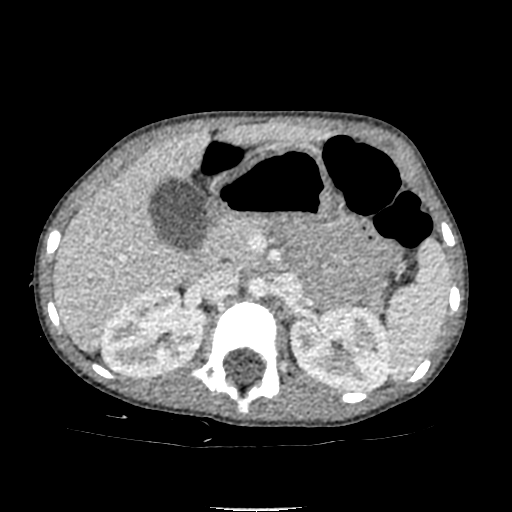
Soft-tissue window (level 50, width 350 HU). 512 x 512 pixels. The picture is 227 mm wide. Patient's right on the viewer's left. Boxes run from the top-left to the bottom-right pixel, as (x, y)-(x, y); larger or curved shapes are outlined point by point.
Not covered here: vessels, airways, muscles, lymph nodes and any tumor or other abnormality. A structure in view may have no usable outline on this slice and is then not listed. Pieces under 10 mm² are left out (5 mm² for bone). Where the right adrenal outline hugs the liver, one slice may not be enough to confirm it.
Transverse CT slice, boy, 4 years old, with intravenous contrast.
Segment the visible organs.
- Spinal canal: (223, 348)-(264, 383)
- Liver: outline (200, 131) (209, 137) (195, 168) (188, 174) (168, 174) (158, 178) (144, 200) (145, 216) (153, 233) (185, 259) (179, 281) (171, 287) (128, 299) (106, 320) (97, 348) (93, 351) (82, 349) (64, 327) (54, 293) (56, 256) (68, 226) (99, 190) (149, 149) (175, 136); (219, 123)-(333, 142)
- Gallbladder: outline (168, 176) (178, 176) (191, 181) (205, 199) (209, 229) (203, 247) (197, 252) (185, 252) (171, 246) (157, 234) (149, 221) (146, 209) (148, 193) (156, 182)
- Spleen: outline (428, 239) (434, 239) (441, 246) (447, 262) (448, 291) (443, 320) (433, 344) (420, 363) (406, 377) (393, 380) (390, 376) (391, 350) (385, 311) (391, 298) (416, 279) (417, 255)
- Stomach: outline (290, 147) (308, 150) (321, 165) (333, 202) (328, 215) (322, 218) (298, 214) (244, 215) (233, 213) (221, 204) (217, 189) (223, 180) (263, 154)
- Pancreas: (209, 214)-(265, 268); (362, 290)-(384, 313)
- Duodenum: outline (207, 246) (210, 246) (213, 249) (213, 261) (211, 265) (191, 285) (186, 287) (182, 283) (182, 279) (186, 270) (187, 258) (191, 255) (197, 254); (208, 196)-(222, 223)
- Small intestine: outline (336, 210) (343, 210) (364, 221) (378, 239) (400, 248) (403, 255) (390, 272) (385, 286) (372, 290) (355, 302) (322, 308) (305, 294) (301, 282) (282, 263) (280, 251) (268, 242) (266, 230) (272, 217) (323, 220)
- Large intestine: (198, 139)-(247, 178); outline (337, 133) (349, 134) (388, 152) (404, 182) (423, 198) (424, 206) (435, 221) (435, 228) (432, 235) (415, 249) (406, 250) (381, 239) (366, 220) (352, 214) (342, 203) (319, 156) (323, 141)
- Right kidney: outline (166, 290) (179, 294) (182, 308) (198, 309) (203, 313) (204, 328) (196, 351) (180, 365) (156, 375) (130, 375) (111, 368) (104, 360) (101, 347) (108, 321) (129, 301)
- Left kidney: outline (350, 306) (363, 308) (375, 315) (387, 337) (387, 377) (373, 389) (346, 390) (318, 381) (299, 365) (292, 352) (290, 334) (294, 323) (309, 320) (316, 324) (326, 311)
- Bones: (48, 231)-(60, 253); (48, 302)-(59, 325); (93, 364)-(112, 378); outline (242, 302) (257, 304) (272, 315) (276, 327) (273, 341) (279, 388) (271, 397) (260, 395) (250, 400) (247, 403) (247, 411) (241, 411) (238, 402) (244, 400) (252, 388) (258, 388) (262, 383) (267, 362) (260, 353) (243, 346) (231, 349) (224, 355) (224, 380) (228, 386) (235, 389) (235, 399) (227, 392) (215, 389) (212, 391) (193, 374) (209, 359) (213, 334) (220, 316) (235, 304); (343, 392)-(365, 402); (409, 360)-(429, 381); (441, 223)-(453, 246); (449, 287)-(457, 310)
- Skin surface: outline (230, 110) (309, 110) (364, 115) (399, 130) (421, 155) (461, 236) (467, 261) (468, 300) (463, 329) (451, 356) (436, 377) (415, 396) (377, 415) (343, 426) (240, 427) (147, 409) (119, 400) (82, 379) (49, 343) (36, 309) (32, 272) (42, 228) (58, 201) (108, 149) (135, 130) (175, 116)